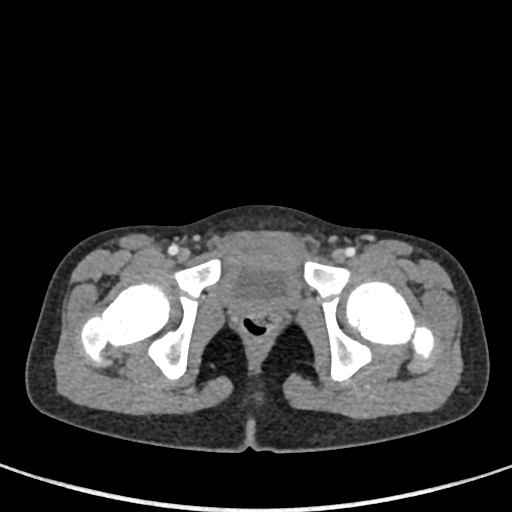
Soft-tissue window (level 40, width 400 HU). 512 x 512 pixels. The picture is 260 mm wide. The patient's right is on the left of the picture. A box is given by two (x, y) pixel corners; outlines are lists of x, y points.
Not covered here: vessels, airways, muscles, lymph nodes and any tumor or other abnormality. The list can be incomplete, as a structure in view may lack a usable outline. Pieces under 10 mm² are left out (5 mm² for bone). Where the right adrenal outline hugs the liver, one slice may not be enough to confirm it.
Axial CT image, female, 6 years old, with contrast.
Anatomy:
| Organ or tissue | Where |
|---|---|
| Urinary bladder | outline (245, 262) (267, 262) (291, 266) (297, 274) (301, 292) (297, 306) (288, 308) (225, 305) (220, 297) (224, 278) (231, 266); about 8.5 cm² on this slice |
| Rectum | (240, 312)-(279, 341); about 2.2 cm² on this slice |
| Uterus and cervix | (239, 307)-(270, 312) |
| Right proximal femur | outline (140, 285) (155, 286) (165, 294) (168, 302) (166, 322) (156, 331) (133, 341) (122, 344) (113, 344) (108, 341) (100, 349) (96, 358) (91, 357) (82, 340) (84, 326) (90, 319) (100, 318) (126, 289); about 9.6 cm² on this slice |
| Left proximal femur | outline (367, 283) (387, 284) (405, 301) (413, 322) (411, 334) (406, 341) (402, 343) (372, 341) (364, 337) (355, 324) (349, 322) (347, 303) (350, 294) (359, 286); (413, 327)-(433, 356); about 9.4 cm² on this slice |
| Other bones | outline (211, 260) (215, 260) (219, 264) (218, 278) (212, 284) (204, 287) (195, 298) (195, 318) (187, 349) (185, 369) (178, 377) (170, 378) (150, 356) (150, 347) (160, 338) (176, 330) (182, 322) (184, 315) (182, 299) (188, 294) (179, 285) (176, 278) (177, 274); (304, 262)-(348, 296); outline (331, 300) (334, 300) (336, 303) (335, 318) (338, 327) (349, 338) (366, 347) (370, 353) (369, 360) (345, 379) (336, 379) (332, 375) (332, 353) (324, 313) (324, 305) (326, 302) |
| Outer skin contour | outline (247, 205) (284, 206) (337, 224) (401, 232) (433, 242) (449, 252) (471, 282) (485, 330) (489, 376) (478, 405) (458, 421) (420, 434) (361, 447) (312, 453) (207, 453) (157, 447) (86, 431) (53, 419) (36, 408) (26, 389) (28, 350) (48, 284) (72, 248) (94, 234) (113, 228) (184, 224) |